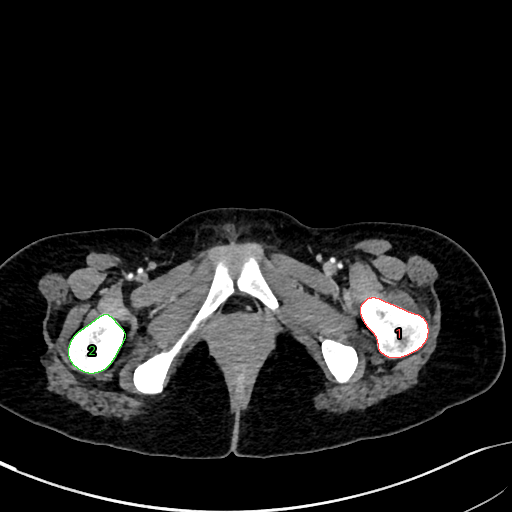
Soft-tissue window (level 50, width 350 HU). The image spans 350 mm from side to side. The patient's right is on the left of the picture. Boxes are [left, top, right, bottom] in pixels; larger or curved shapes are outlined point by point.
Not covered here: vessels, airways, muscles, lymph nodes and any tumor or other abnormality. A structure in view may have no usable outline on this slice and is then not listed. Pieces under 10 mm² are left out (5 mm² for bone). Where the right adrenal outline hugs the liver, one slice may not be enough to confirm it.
Axial CT, female aged 15, contrast given.
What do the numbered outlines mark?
1: left proximal femur
2: right proximal femur
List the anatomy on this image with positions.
The right proximal femur is at [68, 314, 125, 373]; about 11.0 cm² on this slice. The left proximal femur is at outline 369,297 379,298 423,317 427,323 428,333 422,346 401,357 388,357 381,353 378,349 376,337 366,326 360,314 361,304; about 13.0 cm² on this slice. The other bones are at outline 219,264 226,268 232,283 232,292 211,313 202,318 187,334 169,364 161,390 155,393 140,391 135,386 133,380 136,368 154,356 170,351 189,330 208,296; outline 251,258 257,264 264,281 277,301 277,306 273,309 266,305 258,297 241,290 238,286 238,280 242,273 244,265; [322, 340, 357, 382]. The outer skin contour is at outline 216,208 278,210 317,228 358,222 395,222 421,226 447,236 479,265 499,305 505,334 505,357 497,379 479,395 404,431 332,449 277,457 230,455 214,459 182,459 145,455 76,441 1,409 0,263 3,260 32,242 56,234 104,228 133,228 160,234 194,214.